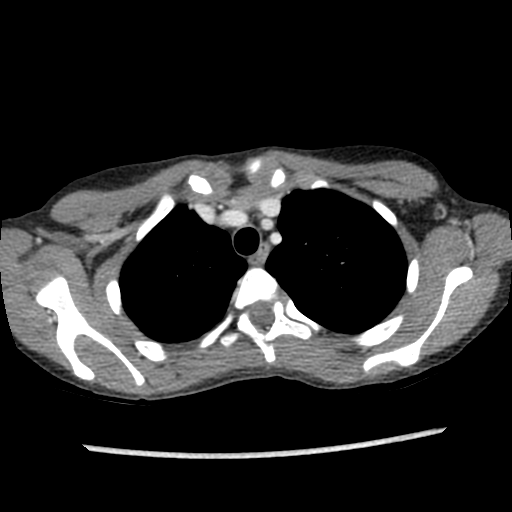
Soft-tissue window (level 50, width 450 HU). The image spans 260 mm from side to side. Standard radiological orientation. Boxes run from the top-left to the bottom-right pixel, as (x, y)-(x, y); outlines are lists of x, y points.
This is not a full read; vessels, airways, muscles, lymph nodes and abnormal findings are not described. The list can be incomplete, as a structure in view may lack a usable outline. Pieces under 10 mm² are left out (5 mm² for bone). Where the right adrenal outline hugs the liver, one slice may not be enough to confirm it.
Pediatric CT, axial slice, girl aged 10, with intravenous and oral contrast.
Anatomy:
- Spinal canal: (249, 302)-(273, 326)
- Right lung: outline (178, 206) (186, 207) (207, 225) (226, 232) (232, 245) (240, 230) (252, 228) (257, 233) (257, 247) (251, 253) (236, 252) (247, 266) (235, 282) (225, 311) (213, 325) (192, 339) (159, 341) (147, 335) (127, 313) (120, 291) (120, 276) (125, 263) (148, 233); about 31.6 cm² on this slice
- Left lung: outline (319, 189) (343, 194) (376, 212) (393, 229) (405, 255) (405, 287) (401, 296) (384, 317) (357, 333) (330, 329) (305, 315) (266, 268) (268, 257) (282, 241) (278, 228) (282, 201) (295, 190); about 38.2 cm² on this slice
- Esophagus: (248, 241)-(270, 265)
- Skeleton: outline (58, 277) (62, 277) (66, 281) (73, 303) (87, 324) (111, 342) (140, 373) (143, 377) (143, 382) (140, 385) (136, 383) (127, 366) (109, 348) (84, 333) (80, 333) (74, 338) (73, 349) (77, 358) (92, 371) (93, 377) (85, 379) (74, 372) (70, 361) (57, 342) (57, 314) (36, 300) (38, 293); (106, 282)-(119, 313); outline (165, 196) (170, 197) (173, 201) (172, 207) (142, 237) (138, 239) (136, 237) (138, 230) (155, 212) (160, 202); (136, 341)-(164, 361); (188, 175)-(210, 193); outline (228, 317) (230, 319) (226, 326) (210, 344) (204, 346) (203, 342) (206, 337); (222, 336)-(235, 345); (236, 268)-(276, 307); outline (243, 314) (247, 316) (250, 323) (255, 328) (256, 332) (263, 336) (261, 340) (267, 346) (271, 346) (273, 348) (274, 359) (272, 361) (268, 361) (265, 358) (264, 353) (255, 341) (256, 337) (238, 326) (240, 316); outline (289, 301) (293, 303) (295, 308) (301, 314) (311, 320) (317, 328) (315, 329) (309, 325) (308, 327) (310, 334) (306, 338) (302, 338) (293, 334) (282, 333) (273, 338) (267, 339) (266, 335) (275, 321) (274, 305) (277, 302) (279, 302) (285, 309); (272, 170)-(284, 187); (312, 180)-(326, 187); outline (396, 317) (399, 317) (401, 320) (397, 328) (389, 337) (373, 345) (367, 346) (359, 342) (367, 331) (379, 324); outline (464, 266) (471, 270) (471, 277) (465, 282) (457, 285) (450, 294) (448, 304) (441, 319) (424, 340) (419, 349) (417, 359) (408, 365) (402, 365) (395, 360) (383, 361) (366, 370) (363, 366) (369, 358) (377, 354) (391, 352) (405, 347) (422, 336) (431, 325) (439, 309) (444, 292) (446, 277) (452, 270); (374, 202)-(395, 223); (407, 260)-(418, 291)
- Outer skin contour: outline (344, 145) (382, 145) (418, 154) (432, 163) (459, 193) (493, 205) (510, 216) (510, 298) (488, 326) (449, 360) (407, 379) (358, 388) (322, 389) (271, 377) (239, 381) (182, 397) (127, 400) (86, 391) (56, 378) (31, 360) (17, 344) (1, 302) (1, 222) (35, 209) (74, 180) (115, 166) (266, 146) (325, 148)